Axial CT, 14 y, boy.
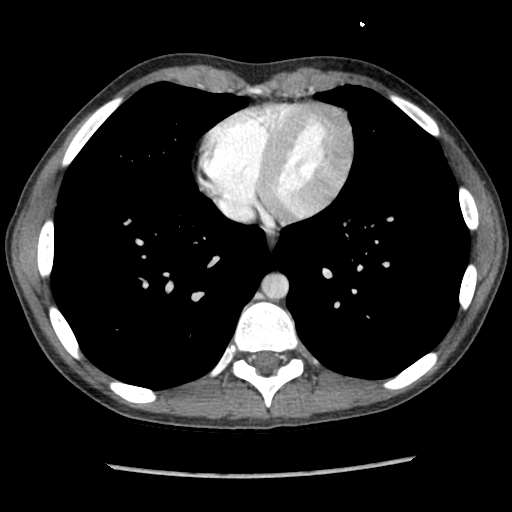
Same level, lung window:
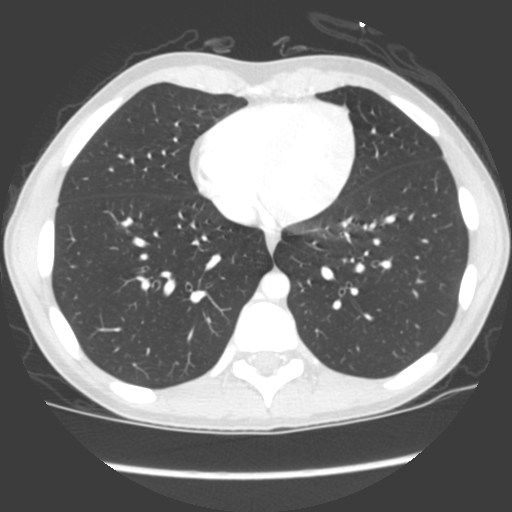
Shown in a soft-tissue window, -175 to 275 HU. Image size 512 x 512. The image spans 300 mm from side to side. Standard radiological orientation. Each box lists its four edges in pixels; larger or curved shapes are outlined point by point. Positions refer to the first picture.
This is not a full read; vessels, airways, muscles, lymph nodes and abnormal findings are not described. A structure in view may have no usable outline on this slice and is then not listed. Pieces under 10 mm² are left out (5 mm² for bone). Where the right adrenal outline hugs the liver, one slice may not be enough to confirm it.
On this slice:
[{"structure": "spinal canal", "location": ["left=253, top=351, right=280, bottom=373"]},
{"structure": "right lung", "location": ["outline (158, 82) (211, 94) (232, 94) (247, 101) (245, 106) (219, 120) (197, 138) (191, 149) (189, 168) (198, 191) (226, 218) (263, 231) (272, 269) (262, 277) (241, 308) (223, 352) (208, 371) (177, 385) (151, 389) (114, 377) (86, 356) (54, 298) (52, 268) (54, 214) (66, 171) (116, 110) (141, 89) with a hole (135, 237) (140, 237) (144, 245) (137, 246) (133, 242) with a hole (216, 254) (220, 260) (207, 269) (205, 265) with a hole (163, 271) (170, 273) (175, 284) (169, 294) (163, 291) (167, 280) (161, 274) with a hole (139, 275) (150, 283) (146, 290) (141, 287) with a hole (198, 289) (206, 294) (198, 302) (193, 302) (189, 296)"]},
{"structure": "left lung", "location": ["outline (346, 85) (376, 92) (435, 140) (455, 181) (459, 211) (469, 236) (467, 263) (457, 293) (457, 310) (448, 329) (433, 347) (412, 363) (394, 375) (377, 379) (335, 371) (304, 344) (286, 303) (290, 280) (273, 264) (273, 252) (282, 230) (327, 208) (350, 175) (354, 161) (354, 132) (348, 110) (344, 105) (323, 101) (316, 96) (319, 92) with a hole (385, 259) (390, 261) (388, 268) (379, 264) with a hole (324, 265) (334, 274) (330, 280) (321, 274)"]},
{"structure": "heart", "location": ["outline (302, 100) (338, 106) (349, 119) (353, 160) (339, 191) (321, 211) (286, 225) (242, 222) (226, 216) (197, 185) (200, 149) (206, 132) (221, 119) (248, 106)"]},
{"structure": "esophagus", "location": ["left=264, top=227, right=276, bottom=238"]},
{"structure": "bones", "location": ["left=37, top=222, right=53, bottom=274", "outline (52, 308) (54, 308) (60, 313) (69, 326) (77, 343) (77, 357) (73, 356) (64, 347) (57, 336) (50, 319) (50, 310)", "outline (118, 98) (120, 99) (120, 101) (117, 106) (92, 133) (73, 158) (69, 162) (64, 163) (63, 159) (66, 150) (81, 127) (99, 109)", "left=111, top=382, right=154, bottom=403", "outline (231, 346) (235, 348) (231, 355) (231, 358) (224, 367) (214, 375) (212, 372) (222, 359) (227, 349)", "outline (293, 359) (298, 359) (301, 361) (303, 368) (301, 373) (280, 386) (273, 394) (270, 404) (268, 406) (265, 404) (264, 397) (261, 392) (246, 379) (237, 376) (233, 370) (234, 363) (239, 360) (243, 360) (255, 369) (257, 375) (269, 378) (275, 376) (280, 368) (286, 366)", "left=235, top=302, right=297, bottom=351", "left=252, top=89, right=259, bottom=92", "outline (428, 354) (433, 354) (435, 356) (435, 362) (425, 373) (417, 379) (403, 387) (396, 389) (389, 388) (384, 385) (387, 382) (396, 378) (405, 369)", "outline (393, 96) (415, 106) (422, 111) (435, 123) (438, 132) (436, 134) (433, 134) (422, 127) (394, 102) (392, 99)", "left=459, top=188, right=478, bottom=228", "left=460, top=266, right=476, bottom=308"]},
{"structure": "skin surface", "location": ["outline (175, 53) (210, 54) (243, 62) (273, 62) (308, 56) (362, 60) (413, 86) (459, 130) (498, 194) (510, 227) (510, 260) (473, 341) (459, 360) (427, 389) (391, 409) (351, 419) (274, 429) (197, 429) (149, 423) (120, 415) (77, 388) (47, 358) (26, 320) (3, 252) (4, 235) (20, 194) (53, 140) (87, 102) (131, 67) (157, 56)"]}]